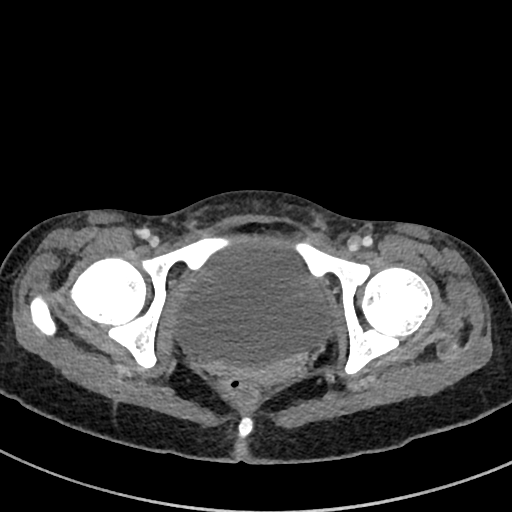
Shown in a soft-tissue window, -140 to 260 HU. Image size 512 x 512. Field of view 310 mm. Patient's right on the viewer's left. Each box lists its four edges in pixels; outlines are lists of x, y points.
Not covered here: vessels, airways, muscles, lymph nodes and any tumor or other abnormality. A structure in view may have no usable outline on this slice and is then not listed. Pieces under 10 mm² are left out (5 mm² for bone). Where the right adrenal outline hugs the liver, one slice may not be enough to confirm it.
Axial CT image, 15-year-old girl, with contrast.
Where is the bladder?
Outline (250, 241) (281, 242) (299, 254) (326, 305) (327, 338) (313, 351) (294, 353) (249, 371) (196, 361) (184, 351) (175, 331) (184, 290) (191, 277) (217, 251).
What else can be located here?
Rectum: outline (227, 377) (236, 377) (249, 383) (262, 393) (263, 398) (259, 402) (249, 406) (241, 406) (231, 402) (222, 394) (219, 388) (219, 382) (223, 378)
Uterus with cervix: outline (287, 359) (295, 360) (297, 372) (290, 380) (282, 384) (274, 386) (258, 385) (251, 382) (245, 376) (245, 374) (248, 372) (256, 372) (265, 369)
Head of the right femur: outline (35, 297) (39, 297) (43, 301) (49, 312) (49, 316) (55, 325) (55, 331) (51, 335) (48, 335) (43, 332) (34, 324) (30, 310) (30, 304); outline (110, 258) (123, 260) (133, 266) (140, 274) (145, 286) (141, 309) (133, 318) (120, 324) (103, 323) (89, 318) (78, 309) (72, 297) (74, 286) (84, 271) (92, 264)
Head of the left femur: outline (391, 268) (400, 268) (416, 274) (426, 285) (431, 297) (431, 306) (424, 320) (414, 331) (405, 335) (388, 335) (378, 331) (368, 321) (363, 310) (365, 290) (369, 281) (380, 272)
Remaining bones: outline (205, 238) (221, 238) (227, 243) (211, 253) (197, 269) (190, 268) (183, 260) (177, 260) (169, 267) (165, 277) (165, 299) (154, 333) (153, 350) (156, 361) (151, 367) (145, 368) (137, 362) (125, 346) (110, 337) (108, 332) (115, 325) (124, 324) (143, 316) (153, 301) (154, 285) (151, 276) (142, 264) (143, 261); left=240, top=418, right=251, bottom=436; outline (302, 243) (328, 255) (363, 264) (369, 268) (368, 276) (356, 286) (353, 295) (357, 322) (363, 332) (374, 328) (382, 334) (394, 336) (398, 340) (398, 344) (393, 349) (371, 359) (355, 373) (349, 374) (345, 370) (350, 353) (350, 338) (340, 279) (332, 271) (327, 271) (321, 276) (314, 275) (296, 248) (298, 244)
Body surface (skin): outline (236, 190) (285, 192) (353, 218) (421, 224) (469, 245) (510, 293) (510, 405) (463, 427) (389, 451) (317, 463) (252, 465) (198, 461) (121, 445) (62, 425) (1, 395) (0, 264) (25, 233) (44, 220) (68, 212) (111, 208) (141, 214) (164, 214) (216, 194)